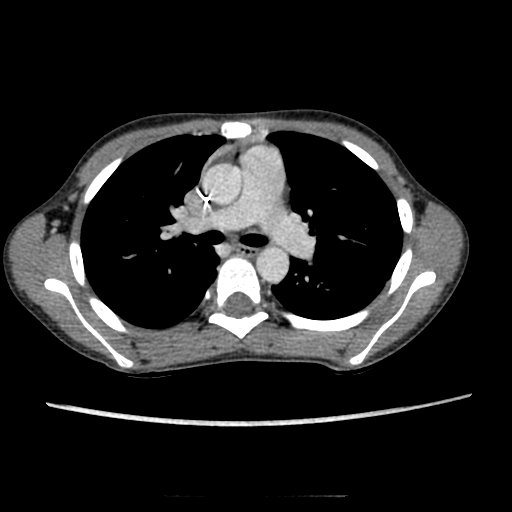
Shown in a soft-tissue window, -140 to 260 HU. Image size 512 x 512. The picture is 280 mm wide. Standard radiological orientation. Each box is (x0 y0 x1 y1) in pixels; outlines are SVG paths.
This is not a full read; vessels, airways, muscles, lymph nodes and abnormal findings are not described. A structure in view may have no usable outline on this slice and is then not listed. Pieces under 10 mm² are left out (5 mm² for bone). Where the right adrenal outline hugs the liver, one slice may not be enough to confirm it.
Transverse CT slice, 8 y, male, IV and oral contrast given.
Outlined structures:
| Label | Position |
|---|---|
| Right lung | outline M175 136H220L223 142L207 156L197 182L184 193L181 202L167 206L173 221L159 226V238L173 241L183 234H200L210 242H219L211 244L219 260L213 280L192 311L171 325L145 327L125 319L94 290L84 266L82 225L90 203L123 163L141 150Z with a hole M182 160L184 163L174 178L171 175L173 170Z with a hole M135 251L138 254L134 258H121L122 253L126 255Z; area 53.1 cm² |
| Vertebral canal | (225 292 251 318) |
| Esophagus | (231 242 255 257) |
| Left lung | outline M275 132L308 134L341 146L379 177L395 202L401 227L399 256L378 293L352 313L333 319L305 317L288 309L272 290L288 274L292 259L301 260L310 267L314 265L317 241L316 234L311 232L316 230L310 226V221L292 208V188L284 157L269 137Z with a hole M336 233L363 241L366 245L339 240Z; area 47.8 cm² |
| Bone | outline M50 278L62 281L67 286L75 306L81 316L117 353L128 359L132 363L130 366L128 367L125 365H120L118 363L112 353L82 323L69 300L63 294L46 288L44 282Z; (69 244 83 284); outline M116 160H119V163L115 169L94 195L86 201L84 197L90 184L104 168Z; outline M92 299H96L104 304L114 314L123 327L122 331L112 328L99 317L91 305Z; outline M260 312L267 314V317L255 325L243 337H238L231 331L209 320V318L216 313L222 314L227 317L239 319L243 317L248 318Z; (217 258 260 305); (222 122 251 137); outline M360 312H364L365 315L357 324L343 330L335 331H320L299 328L296 327L288 317L290 315H293L310 320L323 321L345 318Z; (344 142 377 167); outline M425 271H432L435 274L434 281L428 285L418 288L410 296L402 312L379 335L363 359L358 363H352L350 359L362 352L368 346L377 331L397 313L402 306L413 281L417 276Z; outline M408 250L410 251L412 256L409 267L401 283L393 291L390 292L392 284V275L396 265L400 258Z; (398 200 412 231) |
| Body surface (skin) | outline M287 109L334 112L375 131L393 148L415 178L458 216L465 228L468 254L456 288L429 324L398 351L375 365L346 372L311 363L239 362L124 375L72 350L16 298L1 272V245L15 225L62 184L83 154L102 136L127 122L156 114Z |